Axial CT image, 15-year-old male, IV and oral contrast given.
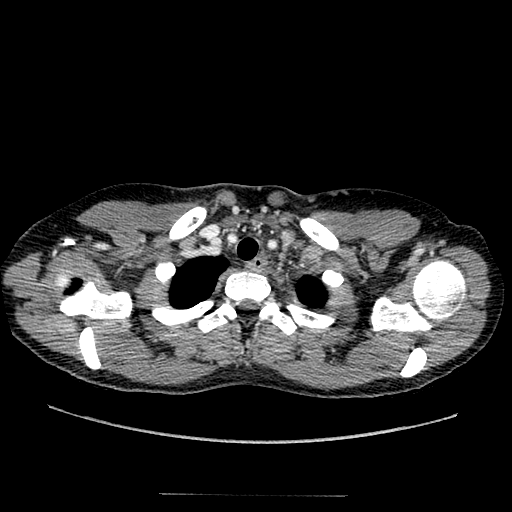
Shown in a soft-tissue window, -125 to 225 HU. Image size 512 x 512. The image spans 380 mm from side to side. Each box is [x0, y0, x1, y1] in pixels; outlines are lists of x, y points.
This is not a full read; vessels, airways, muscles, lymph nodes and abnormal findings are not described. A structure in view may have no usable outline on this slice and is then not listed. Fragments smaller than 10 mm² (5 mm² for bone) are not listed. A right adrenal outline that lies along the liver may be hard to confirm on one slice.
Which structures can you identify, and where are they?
Spinal canal at outline 244,299 253,299 258,305 257,313 249,319 243,318 238,312 238,305. Right lung: outline 204,256 224,258 227,261 227,265 217,276 213,290 207,297 189,307 176,307 170,300 170,292 174,277 187,262; 10.7 cm². The left lung is at outline 304,276 310,276 314,278 319,283 325,293 324,301 316,307 304,303 298,296 296,287 300,279; 3.7 cm². Esophagus at outline 259,254 264,254 265,256 266,260 264,265 259,271 249,270 246,267 246,265; 1.3 cm². Bones: [59, 277, 66, 285]; outline 88,282 92,282 100,293 108,296 118,292 127,293 131,300 131,309 129,314 123,318 93,318 85,314 80,313 68,315 63,312 60,309 61,303 68,297 81,291; outline 87,327 91,328 94,337 96,353 100,363 100,366 97,368 92,368 86,364 79,347 80,334; outline 205,301 212,302 212,305 209,309 201,315 182,323 168,325 156,319 152,314 153,310 157,307 168,307 169,309 174,310 187,310; outline 168,262 173,264 175,271 170,277 164,282 162,282 156,277 155,270 159,264; outline 195,207 202,207 205,210 206,213 203,221 187,235 181,238 172,239 170,237 170,230 172,226 186,212; outline 227,301 234,309 236,313 235,317 230,318 225,314 223,316 226,320 224,324 216,326 208,331 203,331 199,327 199,321 214,312; outline 242,272 245,272 247,274 251,273 263,276 266,279 266,282 269,286 269,293 259,301 250,297 245,297 240,300 236,300 229,297 226,294 227,279 232,274 238,274; outline 267,302 275,303 279,311 289,317 292,321 294,320 294,318 287,307 291,304 317,314 328,316 332,318 333,321 324,328 314,328 306,325 299,325 294,321 293,323 296,326 295,329 290,334 287,334 272,322 272,315 269,315 263,319 260,317 259,313; outline 306,218 314,219 327,228 338,241 337,247 335,249 328,249 314,241 302,229 300,225 300,222; outline 328,269 340,274 343,278 343,281 337,287 329,285 322,279 323,273; outline 383,297 387,298 395,304 408,303 430,325 429,329 402,331 393,328 385,328 375,330 373,328 374,326 371,319 374,310 373,308 377,300; outline 416,348 421,348 426,354 426,361 423,367 413,375 401,375 401,371 406,364 409,355; outline 438,261 446,262 459,271 464,280 464,290 456,294 459,300 459,308 455,312 445,317 435,318 430,317 422,311 413,296 413,286 416,276 421,270 429,264. Skin surface: outline 126,183 177,187 216,183 270,185 302,194 369,188 415,198 435,207 451,220 475,229 483,238 503,283 503,301 497,324 485,345 466,363 445,377 400,395 333,400 259,385 228,385 196,393 164,395 121,393 83,383 39,360 15,336 2,297 0,265 21,235 42,218 92,192.